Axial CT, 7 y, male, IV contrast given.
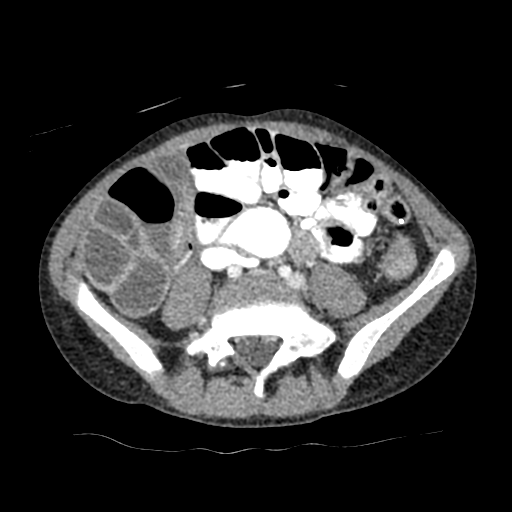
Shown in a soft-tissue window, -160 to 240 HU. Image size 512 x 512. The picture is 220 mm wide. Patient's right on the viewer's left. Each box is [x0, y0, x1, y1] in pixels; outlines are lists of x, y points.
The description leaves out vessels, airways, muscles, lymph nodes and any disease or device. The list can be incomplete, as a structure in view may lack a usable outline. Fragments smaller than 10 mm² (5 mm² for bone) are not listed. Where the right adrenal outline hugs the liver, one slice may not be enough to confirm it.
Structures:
Large intestine: outline 173,151 184,154 189,172 171,223 173,266 169,288 162,303 152,313 128,317 119,311 110,295 92,285 84,272 81,262 84,228 97,198 119,176 146,160; outline 313,142 345,148 384,169 392,178 395,190 409,206 409,221 399,227 380,215 366,211 363,208 363,197 355,190 335,195 318,192 316,190 323,182 324,167; [382, 231, 416, 280]; about 32.1 cm² on this slice. The small intestine is at outline 239,126 270,129 307,141 322,167 321,182 315,191 327,197 350,192 359,195 361,209 379,218 377,234 359,262 345,265 322,258 298,268 287,254 282,253 262,261 257,267 234,263 212,270 197,263 177,277 173,276 176,260 173,225 191,170 183,147; about 39.9 cm² on this slice. Skeleton at outline 80,284 86,286 94,299 113,318 148,346 160,364 160,369 149,373 138,366 123,346 106,329 79,307 77,300; outline 261,302 298,306 310,318 329,329 334,339 318,353 300,355 270,371 263,378 262,394 258,396 254,392 256,378 269,365 283,343 280,336 230,336 227,342 234,352 222,357 214,365 209,363 206,352 200,350 189,353 187,348 212,327 215,315 234,308 246,308 254,304 258,306; outline 443,249 448,250 453,256 453,271 402,312 381,333 356,373 347,378 343,377 338,369 352,338 367,324 391,311 408,297 428,274. The outer skin contour is at outline 287,109 324,116 373,144 421,182 466,230 475,253 476,284 469,317 451,351 424,378 390,398 308,423 281,427 232,428 199,423 112,398 92,387 59,351 40,304 40,257 55,220 88,182 144,138 172,122 203,114 251,118.